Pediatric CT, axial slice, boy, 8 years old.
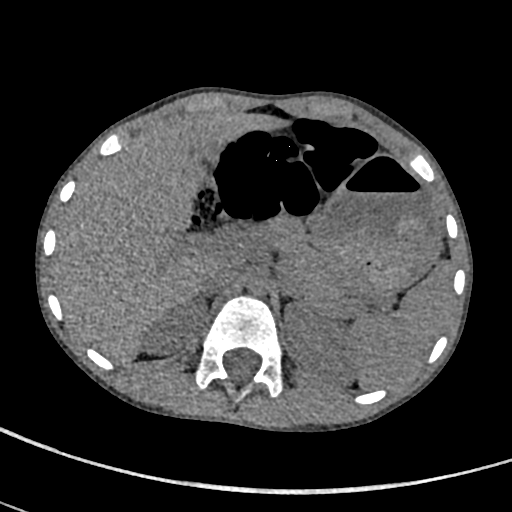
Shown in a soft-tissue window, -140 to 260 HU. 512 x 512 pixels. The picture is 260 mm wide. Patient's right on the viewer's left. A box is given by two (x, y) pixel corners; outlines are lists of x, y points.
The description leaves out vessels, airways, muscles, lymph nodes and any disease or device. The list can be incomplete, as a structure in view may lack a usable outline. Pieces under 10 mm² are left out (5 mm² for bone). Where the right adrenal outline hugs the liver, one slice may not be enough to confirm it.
Structures:
- Vertebral canal: (224, 348)-(259, 380)
- Liver: outline (190, 112) (263, 114) (285, 118) (292, 123) (276, 129) (253, 126) (234, 131) (211, 150) (195, 183) (179, 234) (182, 237) (206, 237) (238, 275) (212, 296) (196, 295) (170, 307) (144, 332) (137, 345) (137, 356) (131, 361) (116, 362) (82, 342) (68, 325) (55, 277) (58, 228) (83, 178) (97, 161) (125, 150) (135, 135) (150, 124); area 75.1 cm²
- Spleen: outline (444, 258) (451, 266) (450, 292) (444, 322) (434, 344) (420, 364) (400, 380) (380, 389) (360, 391) (359, 346) (353, 323) (393, 312) (407, 292); area 17.9 cm²
- Stomach: outline (380, 154) (395, 156) (420, 177) (435, 198) (441, 223) (440, 250) (433, 265) (417, 281) (393, 293) (368, 291) (343, 279) (322, 257) (310, 233) (310, 224) (340, 186) (364, 162); area 33.9 cm²
- Pancreas: outline (285, 217) (296, 217) (302, 221) (315, 251) (338, 278) (375, 296) (397, 294) (397, 304) (388, 311) (374, 315) (339, 318) (288, 294) (274, 270) (278, 255) (265, 250) (248, 250) (243, 243) (245, 235) (253, 228); area 16.2 cm²
- Duodenum: (213, 229)-(249, 265); area 2.3 cm²
- Large bowel: outline (299, 116) (363, 128) (377, 138) (379, 149) (356, 166) (306, 223) (299, 216) (282, 214) (246, 227) (221, 228) (206, 234) (183, 234) (194, 193) (212, 152) (234, 133) (251, 128) (282, 130) (290, 127); area 37.2 cm²
- Right kidney: outline (198, 298) (204, 298) (206, 301) (207, 309) (205, 318) (193, 337) (181, 350) (168, 355) (151, 355) (140, 350) (146, 335) (166, 314) (178, 306); area 5.9 cm²
- Left kidney: outline (294, 301) (307, 304) (328, 318) (344, 321) (350, 325) (357, 358) (356, 378) (350, 385) (339, 387) (328, 383) (313, 374) (301, 361) (284, 323) (284, 310); area 11.0 cm²
- Bone: (44, 230)-(55, 254); (48, 295)-(61, 319); (60, 181)-(74, 201); (87, 349)-(111, 369); (100, 135)-(120, 155); outline (240, 297) (260, 301) (267, 307) (273, 319) (280, 351) (281, 385) (281, 390) (275, 396) (271, 395) (265, 383) (254, 380) (261, 367) (262, 356) (247, 346) (227, 349) (223, 353) (222, 365) (226, 377) (212, 378) (203, 388) (196, 381) (204, 354) (204, 342) (218, 314) (229, 301); (356, 390)-(385, 403); (410, 155)-(433, 181); (429, 337)-(446, 362); (446, 215)-(457, 237); (454, 270)-(464, 293)
- Body surface (skin): outline (198, 87) (224, 87) (268, 94) (333, 92) (350, 96) (392, 118) (435, 158) (453, 191) (465, 223) (472, 257) (471, 293) (463, 329) (451, 356) (428, 385) (400, 406) (369, 423) (326, 433) (278, 433) (162, 416) (138, 409) (102, 388) (76, 365) (53, 337) (38, 301) (35, 250) (42, 213) (54, 186) (75, 158) (109, 126) (161, 98)